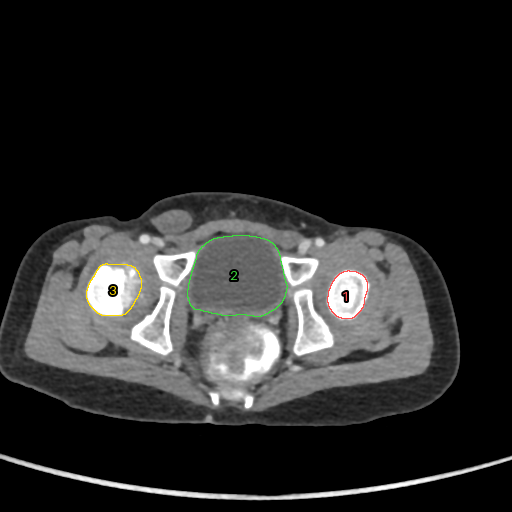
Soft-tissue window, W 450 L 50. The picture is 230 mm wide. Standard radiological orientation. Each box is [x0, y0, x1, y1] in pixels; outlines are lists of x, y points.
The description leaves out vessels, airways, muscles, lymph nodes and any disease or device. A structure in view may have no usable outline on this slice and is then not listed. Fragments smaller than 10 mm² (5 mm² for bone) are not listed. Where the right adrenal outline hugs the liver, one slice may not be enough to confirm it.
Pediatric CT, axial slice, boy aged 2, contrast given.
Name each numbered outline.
1: left proximal femur
2: urinary bladder
3: right proximal femur
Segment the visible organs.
| Organ or tissue | Where |
|---|---|
| Urinary bladder | outline 232,235 267,239 279,252 287,288 282,302 264,315 221,315 194,309 189,303 188,283 198,250 213,238; 13.8 cm² |
| Rectum | outline 236,316 248,317 271,326 282,345 281,357 273,371 249,387 233,387 212,382 204,376 200,364 200,348 206,328 217,320; 9.7 cm² |
| Right proximal femur | outline 105,263 131,265 135,267 141,278 139,294 131,308 125,314 101,315 87,301 86,290 88,284 98,267; 4.8 cm² |
| Left proximal femur | outline 347,270 356,271 365,277 367,281 367,291 361,310 352,318 341,318 336,316 329,308 327,296 328,290 334,278 339,273; 3.2 cm² |
| Other bones | outline 186,253 193,254 193,262 180,281 172,287 173,298 169,311 169,339 171,346 167,352 160,353 137,341 133,337 132,331 137,324 155,310 160,300 161,290 166,284 156,269 155,259 158,256 178,256; outline 285,258 310,258 316,262 316,267 309,278 298,284 294,284 288,279 284,271 283,260; outline 299,290 307,290 310,293 313,310 324,322 331,334 332,341 327,347 309,352 299,352 294,349 294,340 299,328 299,317 295,306 297,303 295,295 |
| Skin surface | outline 193,192 262,196 340,224 396,232 417,243 441,272 455,314 459,362 449,386 420,409 374,421 333,427 265,427 163,424 117,419 76,409 1,377 1,307 22,259 40,236 74,220 134,216 165,198 |